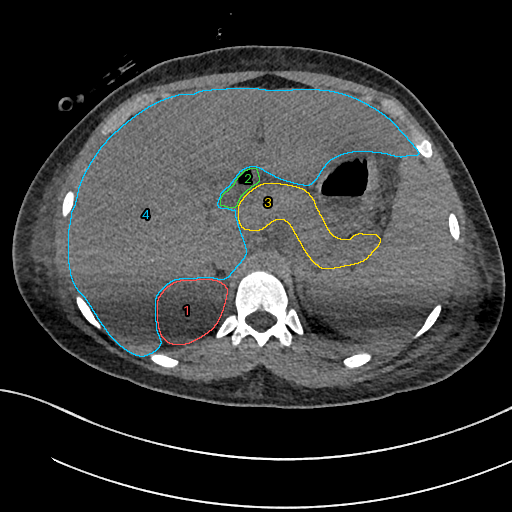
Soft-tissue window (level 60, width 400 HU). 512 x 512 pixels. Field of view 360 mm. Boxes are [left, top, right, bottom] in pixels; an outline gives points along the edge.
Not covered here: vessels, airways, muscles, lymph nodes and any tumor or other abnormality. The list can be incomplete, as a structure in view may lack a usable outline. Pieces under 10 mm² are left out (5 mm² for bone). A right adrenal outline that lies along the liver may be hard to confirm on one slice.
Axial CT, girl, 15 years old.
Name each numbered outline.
1: right kidney
2: duodenum
3: pancreas
4: liver
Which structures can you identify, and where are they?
- Vertebral canal: [245, 311, 275, 331]
- Liver: outline 226,88 319,89 351,96 389,118 419,153 401,157 371,151 344,153 331,159 309,185 280,179 255,166 240,171 220,194 217,204 221,208 235,210 246,248 244,258 224,279 180,278 168,283 155,299 156,329 161,343 152,353 135,355 108,334 72,281 68,263 68,229 78,187 100,147 136,114 171,96
- Spleen: outline 407,157 415,157 425,165 445,205 454,256 451,288 409,336 385,343 357,341 341,333 319,309 310,291 310,281 321,270 358,266 375,252 386,234 401,161
- Stomach: outline 351,155 364,155 373,160 377,171 377,202 373,216 363,230 349,237 340,237 331,230 324,218 316,199 316,189 321,176 333,162
- Pancreas: outline 263,183 287,184 304,189 314,200 327,228 334,236 349,239 358,233 376,234 380,238 378,246 358,263 321,268 310,259 290,225 283,219 276,219 259,230 244,229 238,220 238,205 249,191
- Duodenum: outline 249,168 257,169 259,181 240,197 235,207 227,207 220,205 220,198 222,194 234,183 237,177 244,170
- Left adrenal: outline 297,284 303,284 302,292 312,308 313,314 311,316 308,315 300,302 296,288
- Right kidney: outline 196,279 217,280 225,285 227,294 221,315 214,327 201,337 185,344 169,343 161,336 158,328 158,297 173,282
- Bone: [62, 192, 73, 215]; outline 79,297 89,308 94,319 99,324 99,327 91,323 82,313 77,302 77,299; outline 144,94 148,94 151,99 143,107 131,113 111,131 107,133 102,132 102,128 111,117; [152, 355, 177, 367]; [160, 91, 169, 98]; outline 253,272 265,272 278,280 287,298 285,314 287,315 293,310 297,315 302,332 298,333 286,323 285,327 291,336 288,345 283,344 278,337 271,335 261,346 250,333 234,344 232,337 235,334 235,327 221,337 217,336 227,318 231,316 238,318 236,306 238,288 241,281 with a hole 258,307 268,310 277,318 277,322 263,333 257,332 244,321 244,318; [344, 354, 370, 367]; [364, 95, 371, 103]; outline 386,100 395,103 416,130 430,144 430,156 426,157 421,154 417,149 416,145 399,123 398,117 394,116 392,113 384,108 383,103; outline 437,306 439,306 440,309 434,322 426,330 417,335 417,333 424,325 428,316; [449, 214, 459, 239]
- Body surface (skin): outline 225,46 299,46 360,60 400,82 425,107 451,141 483,203 499,247 505,276 503,308 491,338 452,375 428,387 341,407 284,409 214,405 158,393 107,375 63,349 32,314 14,276 12,240 24,197 46,159 93,106 126,81 166,60